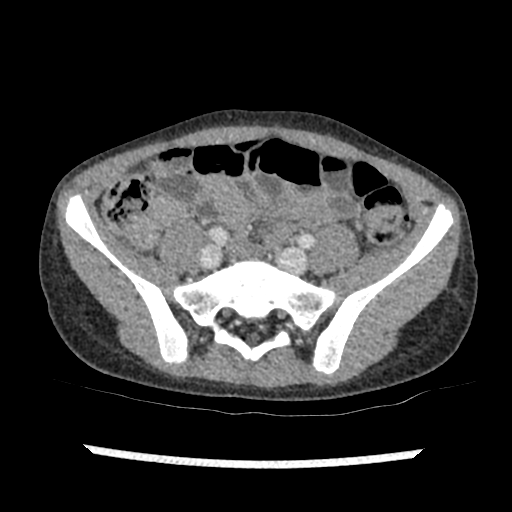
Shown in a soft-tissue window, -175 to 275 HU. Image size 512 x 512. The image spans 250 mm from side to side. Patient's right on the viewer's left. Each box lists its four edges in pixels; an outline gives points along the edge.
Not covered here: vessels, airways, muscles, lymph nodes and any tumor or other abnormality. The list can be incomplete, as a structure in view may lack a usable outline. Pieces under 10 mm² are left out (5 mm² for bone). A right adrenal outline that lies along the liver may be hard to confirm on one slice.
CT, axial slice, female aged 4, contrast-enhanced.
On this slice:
| Organ or tissue | Where |
|---|---|
| Small intestine | outline (263, 136) (279, 136) (347, 159) (351, 193) (360, 213) (347, 220) (296, 231) (275, 252) (262, 257) (229, 257) (226, 253) (230, 240) (228, 231) (221, 225) (195, 217) (168, 225) (149, 251) (140, 252) (134, 247) (139, 222) (152, 210) (155, 201) (154, 179) (139, 168) (143, 163) (172, 146) (229, 143) |
| Large intestine | outline (131, 171) (142, 172) (150, 177) (153, 185) (153, 202) (149, 211) (139, 219) (134, 240) (124, 245) (118, 242) (107, 230) (100, 211) (100, 201) (106, 187) (112, 180); outline (356, 159) (368, 160) (382, 169) (399, 186) (407, 202) (411, 216) (411, 229) (407, 235) (389, 247) (377, 249) (368, 241) (363, 213) (351, 183) (351, 163) |
| Skeleton | outline (76, 195) (80, 196) (107, 249) (122, 265) (161, 291) (173, 317) (186, 337) (187, 354) (183, 361) (167, 362) (162, 357) (151, 315) (133, 282) (108, 257) (67, 223) (66, 208) (69, 199); outline (243, 261) (266, 263) (318, 288) (331, 290) (335, 295) (333, 302) (308, 329) (297, 325) (292, 316) (281, 308) (275, 307) (263, 316) (246, 317) (232, 307) (221, 307) (213, 322) (251, 349) (272, 341) (281, 331) (287, 334) (287, 344) (269, 349) (256, 360) (246, 359) (234, 347) (218, 343) (214, 338) (214, 328) (197, 323) (173, 294) (178, 286) (197, 282); outline (440, 204) (450, 211) (453, 219) (441, 239) (417, 263) (385, 286) (364, 306) (344, 344) (338, 367) (329, 374) (318, 371) (313, 365) (318, 338) (329, 325) (342, 302) (350, 294) (384, 278) (402, 263) (422, 237) |
| Outer skin contour | outline (229, 109) (301, 111) (326, 116) (417, 162) (452, 187) (463, 204) (469, 223) (477, 293) (469, 327) (448, 359) (416, 379) (370, 393) (325, 401) (274, 402) (198, 397) (139, 385) (92, 368) (67, 346) (50, 317) (39, 273) (44, 220) (60, 181) (82, 162) (120, 144) (201, 114) |